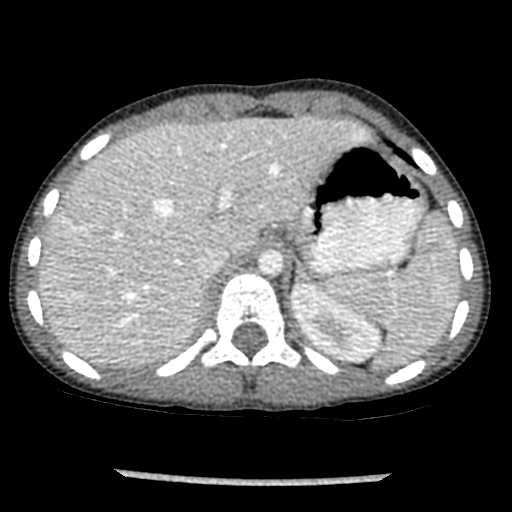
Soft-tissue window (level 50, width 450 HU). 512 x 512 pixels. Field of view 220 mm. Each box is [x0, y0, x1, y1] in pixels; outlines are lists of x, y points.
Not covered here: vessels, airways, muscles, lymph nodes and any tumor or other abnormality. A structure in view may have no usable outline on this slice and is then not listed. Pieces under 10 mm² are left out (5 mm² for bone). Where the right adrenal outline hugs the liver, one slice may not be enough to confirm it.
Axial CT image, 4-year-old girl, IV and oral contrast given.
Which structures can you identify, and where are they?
- Liver: outline 248,117 340,118 363,126 371,136 342,149 328,162 313,185 296,223 281,220 267,224 254,245 230,258 216,271 207,286 191,337 184,347 162,360 128,368 102,367 65,347 56,338 46,317 40,298 39,278 46,229 78,173 105,149 151,126
- Spinal canal: [234, 324, 265, 352]
- Esophagus: [270, 225, 294, 245]
- Left kidney: outline 298,284 312,285 321,289 373,323 381,335 377,351 362,361 344,362 317,348 298,325 292,310 291,294
- Stomach: outline 354,146 376,146 390,152 419,182 426,197 426,211 415,232 411,251 402,262 354,273 324,274 310,266 299,251 298,226 326,168 340,153
- Spleen: outline 432,209 447,223 456,245 460,279 453,315 443,335 424,355 400,368 375,372 372,362 387,339 385,328 338,299 325,283 335,278 405,268 412,259 426,216
- Bones: [27, 291, 43, 323]; [28, 237, 40, 265]; [43, 189, 58, 215]; [63, 352, 99, 379]; [81, 134, 109, 159]; outline 208,328 216,334 216,338 214,340 209,340 205,342 198,349 197,353 194,355 193,358 182,369 166,376 160,375 158,373 158,370 163,365 177,357 187,348 195,344; outline 245,273 255,274 270,285 283,321 283,339 299,355 295,366 276,361 255,365 253,357 269,340 266,330 257,322 249,320 234,328 230,340 246,357 246,364 237,364 228,359 208,366 202,362 202,356 209,352 220,338 217,313 223,290 227,282; [306, 348, 337, 374]; [386, 360, 424, 384]; [412, 149, 435, 174]; [447, 200, 463, 226]; [449, 301, 468, 337]; [459, 248, 473, 279]
- Skin surface: outline 302,78 350,83 387,101 423,135 463,190 481,232 490,276 486,322 466,359 438,381 409,393 305,411 198,411 145,407 80,391 46,371 28,352 14,326 9,305 9,273 14,243 26,210 60,158 99,120 131,102 158,92 195,84 262,84